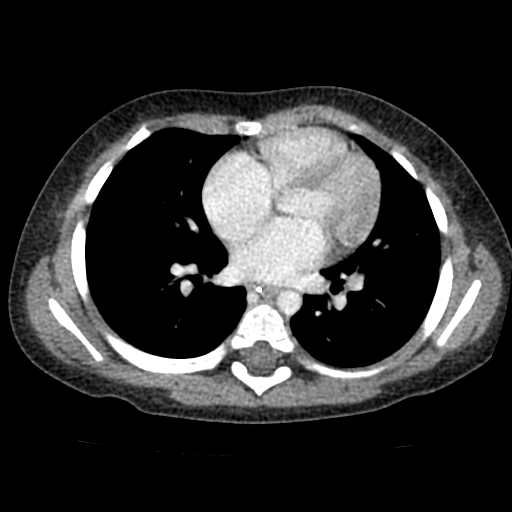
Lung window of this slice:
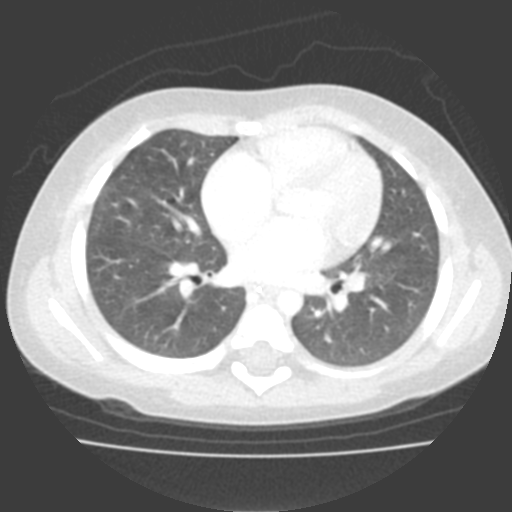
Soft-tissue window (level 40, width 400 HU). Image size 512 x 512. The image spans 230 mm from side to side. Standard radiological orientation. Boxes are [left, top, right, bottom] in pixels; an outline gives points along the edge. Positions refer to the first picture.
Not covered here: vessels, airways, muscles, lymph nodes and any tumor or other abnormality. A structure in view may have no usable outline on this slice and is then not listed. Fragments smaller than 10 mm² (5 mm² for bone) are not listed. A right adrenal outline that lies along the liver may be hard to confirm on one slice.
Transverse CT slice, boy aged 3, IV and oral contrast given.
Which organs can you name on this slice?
Right lung, heart, spinal canal, esophagus and left lung.
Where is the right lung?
Outline 167,129 187,130 205,136 232,136 236,140 211,164 200,190 203,214 211,233 225,252 225,264 213,271 201,269 194,261 174,261 168,266 168,273 171,276 169,283 176,285 186,299 204,286 240,287 244,291 245,304 227,335 208,351 190,357 153,353 119,334 94,299 86,265 90,218 108,178 132,149 with a hole 188,217 199,227 198,234 189,228.
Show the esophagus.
At [250, 281, 277, 301].
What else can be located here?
- Heart: outline 290,126 321,126 350,139 377,170 379,206 368,233 344,257 293,283 272,284 246,275 235,267 228,249 206,216 202,189 213,166 232,148 248,139
- Spinal canal: outline 260,343 268,345 275,352 275,364 267,372 256,372 248,365 245,358 249,350 254,345
- Left lung: outline 368,149 392,159 421,191 437,233 437,272 427,308 400,345 372,361 341,364 313,354 294,333 292,320 311,297 324,302 322,306 310,308 313,318 342,313 349,305 350,295 362,292 370,283 372,276 365,265 366,252 385,252 392,245 389,239 374,233 382,210 384,183 382,171
- Skeleton: outline 51,298 58,303 82,335 99,353 102,358 100,360 97,360 81,340 57,320 49,307 49,300; outline 79,223 81,224 85,236 85,296 83,296 80,293 76,285 71,265 71,242 74,231; [85, 162, 111, 202]; outline 109,335 136,350 161,358 197,358 220,347 222,347 223,353 220,359 210,368 183,373 153,372 143,369 125,358 111,344 108,338; [126, 127, 149, 148]; outline 260,305 269,306 280,316 287,337 293,345 291,350 283,351 275,348 266,339 257,339 250,346 232,346 231,342 238,334 238,330 246,314; outline 234,362 238,362 243,365 246,369 246,372 253,377 271,377 275,371 281,367 288,368 290,374 285,379 271,385 260,394 258,394 253,388 234,374 232,370 232,365; [236, 122, 261, 134]; [312, 364, 377, 377]; outline 394,152 400,154 409,162 415,172 415,177 396,159 393,154; outline 448,260 451,264 452,269 452,284 448,301 442,316 436,326 428,335 425,335 425,321 436,293 442,268; [427, 189, 447, 231]; outline 475,280 479,281 480,286 470,308 454,327 445,342 442,345 439,345 437,343 439,337 451,321 464,296
- Outer skin contour: outline 310,85 358,90 385,100 423,122 461,158 510,232 510,303 493,348 480,366 437,391 367,413 289,423 245,424 156,415 116,399 88,395 51,377 27,357 14,335 9,316 8,292 14,256 26,219 43,185 62,156 86,129 114,108 153,92 173,89 260,91